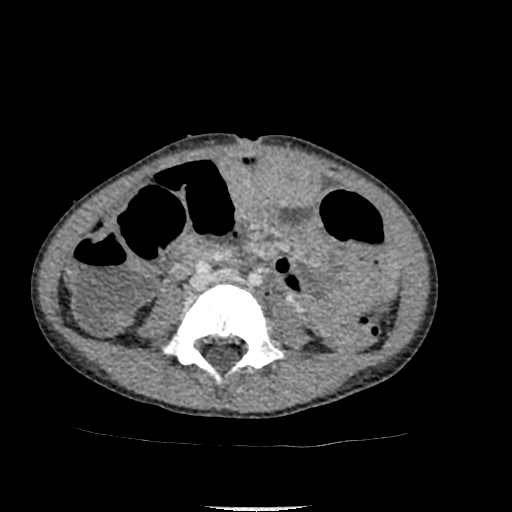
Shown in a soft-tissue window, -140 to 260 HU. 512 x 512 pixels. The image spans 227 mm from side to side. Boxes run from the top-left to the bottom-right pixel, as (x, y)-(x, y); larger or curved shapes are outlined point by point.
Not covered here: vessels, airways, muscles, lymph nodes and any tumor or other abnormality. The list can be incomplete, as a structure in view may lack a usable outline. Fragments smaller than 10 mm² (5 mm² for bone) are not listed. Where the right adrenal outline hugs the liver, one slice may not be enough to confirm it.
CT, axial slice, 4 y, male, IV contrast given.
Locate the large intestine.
Outline (146, 184) (158, 185) (177, 194) (185, 205) (188, 222) (170, 248) (169, 265) (155, 293) (137, 309) (131, 324) (116, 335) (97, 336) (85, 330) (72, 313) (71, 293) (64, 281) (64, 265) (76, 240) (99, 214); outline (375, 312) (379, 312) (381, 314) (380, 333) (376, 341) (369, 347) (358, 351) (341, 351) (324, 343) (325, 335) (342, 325) (351, 316) (358, 313) (370, 314).
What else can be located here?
Small intestine: outline (246, 152) (279, 156) (332, 172) (356, 186) (378, 206) (391, 227) (400, 260) (399, 285) (395, 296) (385, 307) (370, 312) (356, 311) (334, 328) (316, 333) (309, 327) (297, 299) (279, 287) (266, 267) (237, 268) (230, 265) (222, 253) (215, 252) (197, 261) (184, 279) (169, 276) (172, 248) (190, 224) (188, 206) (179, 193) (148, 179) (158, 170) (185, 160)
Bones: outline (219, 284) (229, 284) (250, 293) (260, 307) (270, 343) (283, 355) (260, 368) (245, 365) (233, 371) (248, 351) (244, 339) (231, 333) (227, 336) (216, 333) (197, 338) (193, 347) (219, 376) (218, 381) (197, 364) (183, 364) (175, 353) (167, 353) (164, 349) (177, 335) (186, 312) (200, 295)
Skin surface: outline (210, 133) (250, 138) (283, 135) (311, 142) (377, 178) (411, 211) (433, 254) (437, 300) (423, 341) (397, 372) (345, 398) (288, 415) (253, 419) (210, 417) (179, 413) (118, 394) (78, 372) (53, 349) (38, 324) (31, 296) (34, 263) (50, 231) (78, 199) (105, 180) (174, 142)